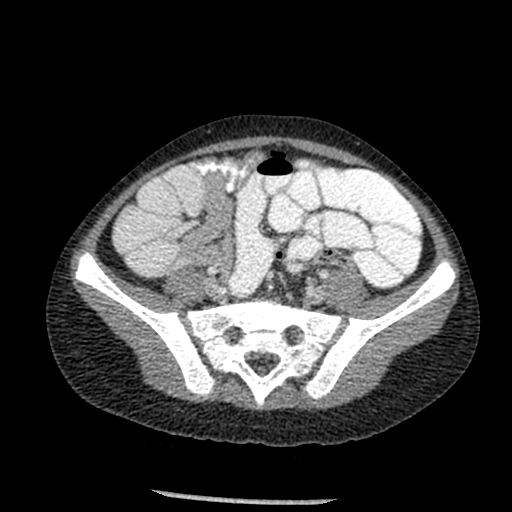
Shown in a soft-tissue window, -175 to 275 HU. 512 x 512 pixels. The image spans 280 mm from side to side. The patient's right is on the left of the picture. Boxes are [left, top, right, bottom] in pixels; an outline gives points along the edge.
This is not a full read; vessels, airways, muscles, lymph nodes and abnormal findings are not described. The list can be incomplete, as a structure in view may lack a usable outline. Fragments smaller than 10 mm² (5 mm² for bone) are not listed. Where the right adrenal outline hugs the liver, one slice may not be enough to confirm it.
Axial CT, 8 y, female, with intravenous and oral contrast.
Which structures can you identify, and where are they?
- Small intestine: outline 271,147 368,168 389,180 408,199 419,219 422,244 414,272 395,287 379,289 367,280 349,251 323,243 298,274 293,275 283,262 276,262 253,289 237,295 200,269 182,269 151,280 133,272 123,263 113,244 112,223 119,210 149,179 182,166 218,183 224,192 233,193 246,182
- Large intestine: outline 244,150 260,150 262,156 252,167 241,185 232,192 221,190 218,185 187,165 191,160 196,158; [314, 248, 348, 269]
- Bones: outline 86,253 94,259 99,268 121,292 140,305 156,313 177,313 201,363 213,380 208,393 196,393 186,386 177,360 159,334 148,323 118,301 76,278 79,259; outline 257,301 340,318 331,338 318,343 322,346 321,356 311,370 302,377 287,376 260,404 237,372 214,367 187,316 190,311 with a hole 292,324 298,325 305,333 304,341 293,347 282,338 283,330 with a hole 230,325 240,327 245,337 238,342 226,342 221,335 with a hole 251,350 276,353 281,365 264,377 258,376 244,361 244,354; outline 444,261 449,264 455,276 446,290 370,337 352,356 327,393 317,398 309,394 305,388 318,373 332,346 350,324 351,317 373,320 395,309 412,296
- Skin surface: outline 245,114 310,117 351,132 393,161 431,198 459,241 479,309 479,334 473,356 462,375 444,394 381,433 340,445 287,448 178,437 93,406 73,390 56,364 46,327 48,291 58,258 85,215 123,176 168,142 203,124